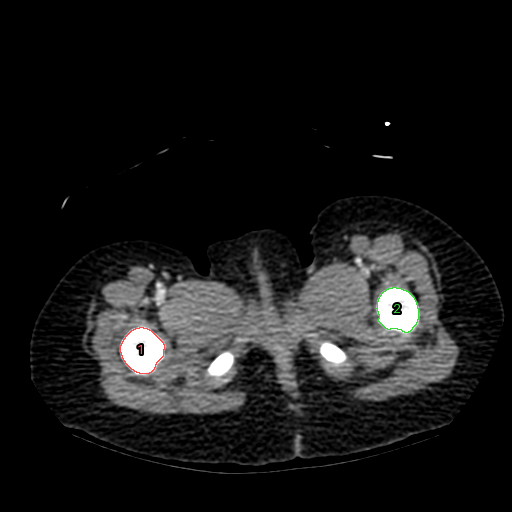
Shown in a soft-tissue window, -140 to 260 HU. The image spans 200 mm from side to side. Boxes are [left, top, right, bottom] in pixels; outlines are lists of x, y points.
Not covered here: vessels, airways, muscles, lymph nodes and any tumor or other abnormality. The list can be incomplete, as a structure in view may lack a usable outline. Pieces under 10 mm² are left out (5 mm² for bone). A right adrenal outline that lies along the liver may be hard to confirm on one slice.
CT, axial slice, female under 2 years old, contrast-enhanced.
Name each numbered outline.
1: right proximal femur
2: left proximal femur
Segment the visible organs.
- Right proximal femur: outline 139,327 151,330 164,344 163,356 156,363 154,369 149,373 139,373 131,369 123,360 120,352 120,345 125,336 131,330
- Left proximal femur: outline 392,287 401,288 408,291 416,301 418,308 418,319 416,324 408,332 404,332 396,328 387,329 378,321 379,315 376,308 378,298 383,291
- Other bones: [208, 352, 233, 376]; [320, 343, 345, 364]
- Skin surface: outline 366,194 402,198 442,218 476,249 497,284 504,315 495,346 473,391 445,426 384,447 343,456 299,458 262,466 180,461 159,464 89,442 63,424 38,391 29,370 29,342 34,322 63,274 88,251 120,240 153,240 182,251 204,274 209,266 206,250 211,243 250,230 273,228 292,240 300,260 306,265 313,256 310,229 318,213 339,198